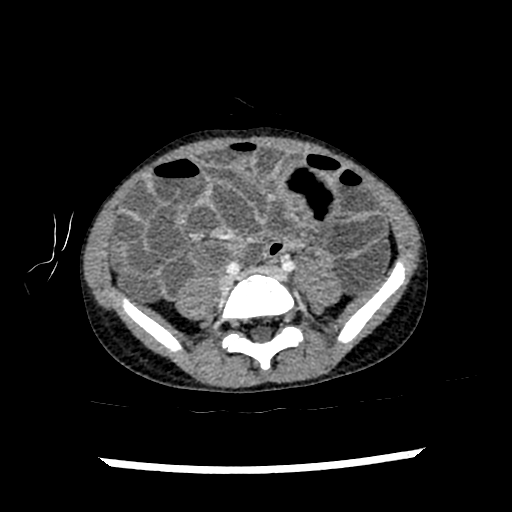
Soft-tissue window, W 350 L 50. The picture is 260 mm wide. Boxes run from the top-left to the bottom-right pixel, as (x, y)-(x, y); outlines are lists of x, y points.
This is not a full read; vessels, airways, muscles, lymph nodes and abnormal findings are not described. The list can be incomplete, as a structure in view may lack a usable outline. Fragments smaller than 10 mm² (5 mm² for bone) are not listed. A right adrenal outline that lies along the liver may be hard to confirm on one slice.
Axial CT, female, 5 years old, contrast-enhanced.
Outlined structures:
- Small intestine: outline (242, 142) (329, 156) (351, 167) (368, 183) (381, 202) (389, 223) (389, 260) (379, 284) (365, 293) (351, 295) (343, 289) (331, 268) (306, 256) (303, 241) (273, 239) (265, 245) (257, 265) (245, 269) (232, 261) (224, 273) (195, 275) (170, 300) (145, 303) (119, 288) (109, 262) (109, 231) (120, 202) (134, 183) (149, 169) (166, 160) with a hole (290, 161) (317, 167) (334, 182) (339, 200) (338, 212) (331, 224) (319, 233) (313, 234) (299, 227) (277, 199) (274, 190) (276, 178)
- Large intestine: outline (274, 241) (298, 242) (303, 244) (305, 247) (301, 251) (293, 250) (283, 253) (279, 256) (277, 263) (267, 263) (264, 260) (264, 254) (268, 244); outline (291, 163) (318, 170) (330, 180) (334, 188) (337, 201) (335, 216) (319, 231) (310, 231) (297, 223) (289, 215) (278, 196) (278, 178) (283, 169)
- Bones: outline (125, 299) (142, 313) (168, 331) (177, 341) (180, 348) (174, 351) (170, 349) (158, 341) (137, 323) (124, 309) (123, 301); outline (286, 327) (297, 328) (301, 332) (302, 339) (298, 342) (297, 345) (285, 347) (276, 352) (270, 358) (269, 367) (267, 369) (263, 369) (260, 363) (254, 357) (240, 351) (229, 351) (226, 347) (222, 346) (224, 338) (233, 333) (237, 334) (241, 338) (245, 338) (252, 343) (266, 343) (280, 334); (223, 274)-(293, 318); outline (398, 262) (404, 268) (404, 278) (401, 284) (380, 305) (362, 328) (349, 341) (343, 342) (340, 340) (338, 337) (346, 323) (379, 291) (391, 275)
- Skin surface: outline (256, 127) (279, 127) (308, 134) (378, 176) (400, 196) (417, 221) (425, 244) (427, 290) (421, 316) (407, 340) (385, 359) (365, 369) (312, 385) (253, 393) (221, 393) (180, 389) (146, 379) (123, 366) (103, 347) (88, 319) (79, 270) (80, 250) (88, 226) (115, 186) (134, 168) (174, 140) (202, 130)